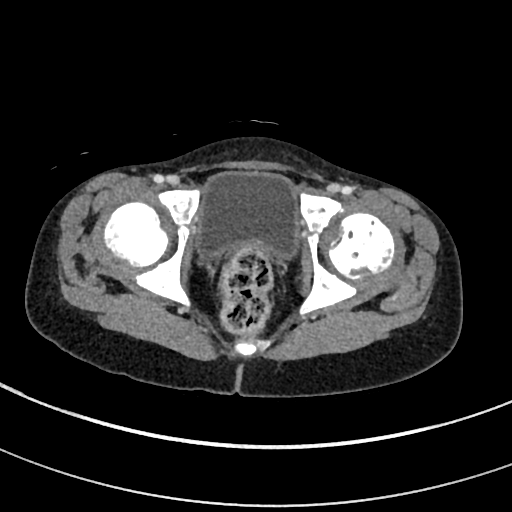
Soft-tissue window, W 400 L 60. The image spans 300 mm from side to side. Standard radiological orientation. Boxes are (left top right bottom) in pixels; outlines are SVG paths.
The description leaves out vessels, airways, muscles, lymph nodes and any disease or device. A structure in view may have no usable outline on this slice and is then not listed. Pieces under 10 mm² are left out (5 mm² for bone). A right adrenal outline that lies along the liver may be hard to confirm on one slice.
CT, axial slice, female aged 9, with contrast.
Anatomy:
| Label | Position |
|---|---|
| Urinary bladder | outline M228 170L277 173L290 179L297 197L299 220L298 250L292 258L283 259L254 243L230 245L210 259L198 254L196 225L204 185L211 174Z |
| Rectum | outline M244 246L259 247L266 254L274 276L269 293L271 313L263 330L251 336L230 333L222 326L219 316L220 271L233 253Z |
| Right femoral head | outline M132 202H141L150 206L157 213L160 227L167 236V245L160 257L151 264L142 267H134L127 259L113 254L106 245L104 237L106 223L112 213L120 206Z |
| Left femoral head | outline M357 213L369 214L383 222L393 238L394 251L390 264L384 270L365 277L351 279L339 272L333 265L328 255V247L338 235L341 221L345 217Z |
| Other bones | outline M171 190H196L199 193L197 208L186 224L188 234L179 266V282L187 297L188 302L186 304L154 293L141 286L137 281L139 275L167 261L178 249V230L180 226L159 198L163 192Z; (236 344 255 354); outline M303 194L323 196L340 204L341 210L336 212L317 233V261L325 270L355 290L350 297L304 313L301 311V308L310 294L314 282V264L308 240L314 232L308 227L302 215L300 197Z |
| Skin surface | outline M236 136H267L300 146L338 166L408 192L441 220L459 258L463 314L458 338L440 361L404 381L340 395H214L149 385L103 371L60 350L33 327L25 305L32 253L46 217L69 191L112 168L166 160Z |